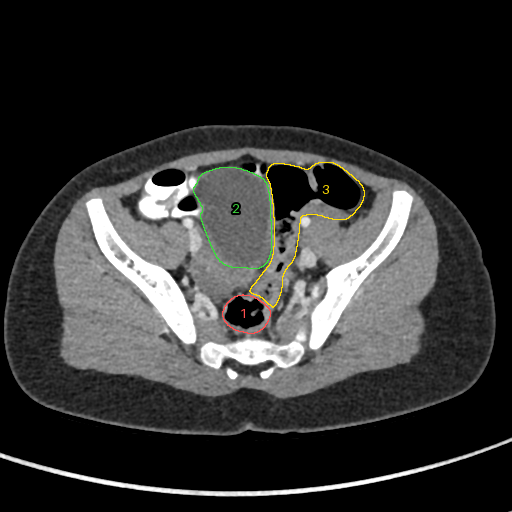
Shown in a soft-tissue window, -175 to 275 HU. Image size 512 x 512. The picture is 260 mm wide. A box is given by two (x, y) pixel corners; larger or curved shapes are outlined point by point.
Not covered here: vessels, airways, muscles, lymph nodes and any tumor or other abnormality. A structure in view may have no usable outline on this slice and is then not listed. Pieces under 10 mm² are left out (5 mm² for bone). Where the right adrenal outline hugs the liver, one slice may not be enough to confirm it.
Axial CT image, female, 5 years old, contrast given.
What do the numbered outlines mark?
1: rectum
2: urinary bladder
3: large intestine
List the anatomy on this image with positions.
Small intestine at outline (167, 167) (174, 167) (196, 175) (190, 188) (199, 207) (195, 217) (185, 215) (177, 218) (153, 219) (140, 211) (137, 200) (144, 182) (153, 172); outline (212, 258) (220, 266) (227, 269) (259, 271) (248, 286) (243, 289) (236, 289) (226, 285) (219, 278) (212, 266); (238, 159)-(266, 174). The urinary bladder is at outline (219, 167) (247, 170) (263, 178) (267, 184) (271, 251) (267, 262) (259, 268) (223, 264) (216, 257) (204, 230) (200, 218) (202, 207) (193, 187) (202, 173). Rectum at (222, 294)-(270, 333). Large intestine at outline (318, 162) (333, 162) (351, 174) (363, 187) (363, 200) (346, 219) (316, 214) (300, 218) (295, 256) (283, 274) (281, 292) (272, 307) (249, 291) (269, 264) (273, 253) (273, 204) (266, 172) (273, 163) (307, 169). Bones: outline (95, 198) (101, 201) (122, 241) (140, 258) (162, 268) (173, 279) (193, 321) (195, 330) (193, 341) (189, 343) (183, 341) (146, 295) (103, 253) (94, 234) (87, 208) (88, 202); outline (300, 334) (304, 337) (302, 352) (294, 363) (284, 367) (270, 359) (256, 363) (244, 363) (229, 356) (224, 357) (217, 366) (212, 366) (206, 363) (202, 357) (202, 348) (208, 343) (229, 345) (245, 340) (259, 340) (276, 346) (285, 346) (291, 343); (228, 371)-(235, 377); (262, 368)-(273, 377); outline (398, 191) (406, 192) (411, 198) (407, 220) (399, 240) (359, 285) (323, 342) (316, 348) (312, 347) (309, 340) (312, 314) (327, 293) (329, 272) (359, 257) (376, 240) (390, 213) (394, 194). The skin surface is at outline (215, 124) (289, 125) (332, 132) (397, 158) (427, 178) (453, 202) (477, 238) (489, 272) (495, 306) (491, 354) (482, 373) (467, 390) (425, 409) (342, 429) (312, 433) (177, 435) (118, 427) (61, 413) (38, 403) (20, 387) (1, 347) (1, 307) (16, 254) (38, 215) (72, 177) (91, 164) (165, 134).